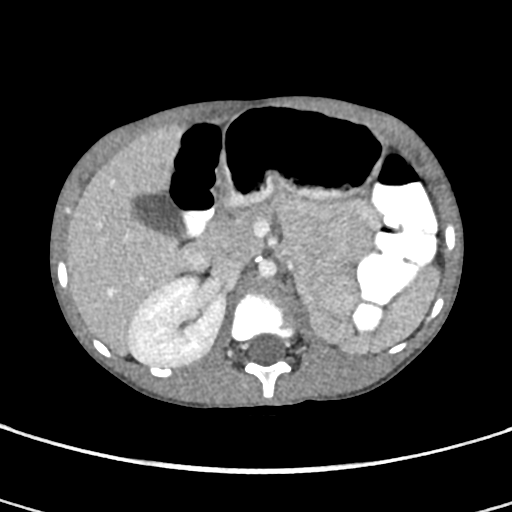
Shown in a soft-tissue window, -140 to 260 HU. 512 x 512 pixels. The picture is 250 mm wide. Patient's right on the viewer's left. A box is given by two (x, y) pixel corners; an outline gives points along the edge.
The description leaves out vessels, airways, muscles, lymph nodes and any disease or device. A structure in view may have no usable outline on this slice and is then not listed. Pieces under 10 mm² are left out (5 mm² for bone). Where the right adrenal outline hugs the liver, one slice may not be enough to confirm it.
CT, axial slice, boy aged 5, contrast given.
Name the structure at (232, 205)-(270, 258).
Pancreas.
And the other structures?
Vertebral canal: (248, 334)-(285, 365)
Liver: outline (181, 119) (188, 120) (188, 124) (181, 132) (171, 158) (167, 192) (136, 191) (127, 199) (132, 220) (178, 243) (181, 266) (173, 279) (149, 293) (133, 310) (125, 333) (127, 354) (123, 357) (91, 332) (76, 307) (67, 276) (68, 229) (85, 189) (121, 147) (151, 128); area 37.8 cm²
Gallbladder: (129, 192)-(186, 240); area 4.5 cm²
Spleen: outline (428, 264) (439, 268) (439, 282) (423, 317) (412, 332) (393, 345) (372, 353) (349, 355) (338, 349) (346, 340) (377, 329) (382, 323) (386, 308); area 7.9 cm²
Stomach: outline (259, 103) (324, 110) (373, 127) (383, 140) (384, 153) (366, 188) (353, 197) (311, 199) (278, 187) (260, 205) (228, 209) (221, 195) (224, 127) (237, 112); area 32.6 cm²
Duodenum: (182, 211)-(231, 271); area 4.5 cm²
Small bowel: outline (278, 189) (316, 201) (363, 197) (381, 218) (372, 238) (373, 249) (357, 261) (354, 269) (360, 291) (359, 301) (350, 317) (355, 334) (337, 345) (314, 332) (292, 272) (276, 254) (283, 231) (269, 198); area 24.9 cm²
Large bowel: outline (203, 119) (214, 119) (222, 124) (222, 154) (214, 213) (202, 232) (195, 238) (189, 238) (182, 214) (168, 195) (168, 188) (173, 157) (182, 133) (193, 122); outline (387, 146) (404, 155) (425, 183) (437, 216) (437, 247) (434, 258) (423, 265) (413, 280) (385, 307) (380, 324) (360, 334) (352, 321) (362, 296) (356, 267) (374, 250) (374, 237) (383, 221) (371, 200) (370, 190); area 32.3 cm²
Right kidney: outline (187, 274) (202, 280) (212, 279) (225, 294) (225, 313) (213, 343) (204, 355) (182, 367) (146, 365) (127, 346) (132, 315) (149, 295); area 16.6 cm²
Bone: (58, 262)-(67, 287); (94, 340)-(110, 356); (150, 367)-(171, 377); (232, 294)-(291, 340); outline (279, 361) (285, 362) (290, 367) (290, 370) (288, 372) (282, 372) (276, 377) (273, 385) (273, 394) (271, 397) (265, 397) (263, 394) (263, 386) (261, 381) (257, 376) (247, 372) (245, 370) (245, 367) (250, 362) (265, 367) (275, 364); (391, 344)-(405, 351); (431, 298)-(443, 317); (445, 226)-(454, 249)
Body surface (skin): outline (294, 96) (335, 98) (380, 110) (412, 128) (431, 149) (451, 185) (463, 226) (463, 265) (449, 313) (435, 336) (412, 361) (378, 387) (357, 397) (315, 400) (283, 407) (208, 408) (198, 411) (155, 401) (107, 371) (80, 344) (64, 318) (50, 275) (50, 230) (64, 181) (80, 157) (97, 140) (115, 128) (149, 114) (204, 100) (226, 98) (262, 103)